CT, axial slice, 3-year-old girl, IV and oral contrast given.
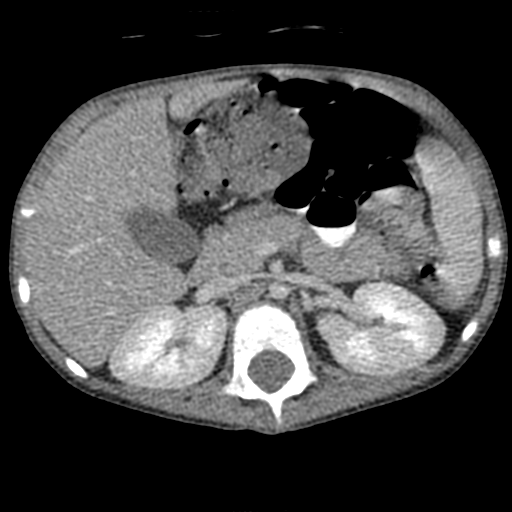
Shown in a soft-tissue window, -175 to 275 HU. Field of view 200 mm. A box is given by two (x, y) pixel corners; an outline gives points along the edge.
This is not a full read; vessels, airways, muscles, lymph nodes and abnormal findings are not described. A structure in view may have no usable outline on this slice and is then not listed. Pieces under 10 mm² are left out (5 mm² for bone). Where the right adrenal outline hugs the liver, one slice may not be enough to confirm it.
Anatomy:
Vertebral canal: (250, 355)-(290, 389). Liver: outline (154, 98) (164, 101) (175, 205) (131, 207) (125, 215) (125, 226) (130, 241) (137, 249) (181, 273) (185, 284) (177, 297) (137, 309) (113, 337) (100, 365) (91, 369) (56, 341) (36, 310) (27, 267) (30, 225) (48, 176) (66, 149) (110, 112); outline (238, 80) (244, 80) (245, 82) (242, 85) (208, 101) (180, 120) (174, 116) (170, 108) (169, 99) (171, 96) (184, 88) (198, 84) (231, 82). The gallbladder is at outline (135, 207) (157, 208) (182, 218) (192, 229) (197, 241) (192, 255) (180, 262) (169, 262) (142, 248) (131, 236) (127, 226) (128, 213). The spleen is at outline (425, 139) (438, 140) (455, 153) (467, 171) (477, 196) (482, 228) (481, 271) (474, 291) (463, 298) (450, 297) (440, 286) (443, 251) (416, 157) (417, 146). The pancreas is at outline (257, 208) (297, 218) (330, 247) (363, 236) (378, 248) (379, 263) (361, 279) (330, 281) (310, 269) (292, 246) (272, 240) (261, 248) (255, 272) (245, 283) (229, 291) (212, 288) (206, 283) (205, 274) (225, 224) (237, 214). The duodenum is at (192, 236)-(215, 276). The small bowel is at outline (296, 75) (323, 76) (382, 90) (417, 108) (431, 124) (430, 130) (417, 139) (411, 149) (412, 182) (378, 197) (360, 228) (341, 242) (323, 239) (301, 216) (271, 202) (273, 189) (306, 161) (310, 136) (301, 120) (270, 94) (261, 94) (256, 89) (256, 82) (262, 76) (283, 78). Large bowel at outline (243, 92) (274, 104) (297, 123) (305, 140) (300, 160) (272, 186) (255, 195) (222, 201) (184, 198) (176, 178) (172, 151) (176, 131) (204, 110); outline (410, 191) (417, 191) (421, 196) (425, 220) (439, 255) (440, 289) (456, 303) (466, 300) (469, 307) (465, 310) (440, 307) (418, 291) (391, 279) (382, 269) (382, 248) (366, 233) (365, 225) (377, 203). Right kidney at outline (201, 305) (215, 306) (226, 317) (220, 355) (203, 378) (176, 389) (146, 389) (120, 381) (113, 375) (109, 363) (112, 350) (120, 335) (140, 315) (164, 306) (182, 310). The left kidney is at outline (369, 282) (398, 285) (435, 310) (445, 332) (443, 344) (435, 356) (418, 367) (396, 374) (363, 373) (334, 360) (317, 330) (316, 319) (323, 313) (359, 319) (362, 312) (354, 303) (353, 294). Bone: (18, 278)-(29, 302); (23, 210)-(31, 214); (66, 359)-(85, 376); outline (264, 305) (278, 308) (293, 321) (308, 369) (315, 378) (299, 393) (289, 395) (281, 401) (279, 420) (267, 400) (258, 397) (244, 398) (224, 390) (230, 384) (234, 373) (235, 327) (245, 311) with a hole (272, 345) (291, 359) (295, 370) (279, 390) (268, 395) (247, 375) (247, 366) (258, 351); (462, 322)-(476, 339); (488, 239)-(499, 255). Body surface (skin) at outline (245, 64) (337, 68) (408, 80) (438, 98) (481, 149) (507, 216) (509, 275) (485, 335) (467, 360) (437, 385) (392, 403) (303, 429) (283, 433) (236, 431) (166, 419) (89, 395) (61, 377) (30, 340) (10, 289) (10, 226) (20, 187) (50, 135) (81, 104) (113, 88) (184, 72).